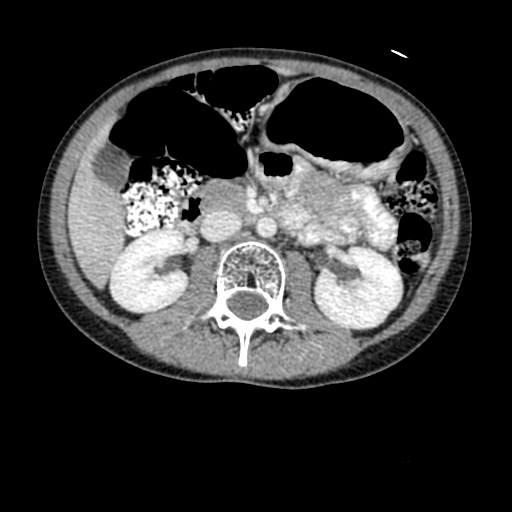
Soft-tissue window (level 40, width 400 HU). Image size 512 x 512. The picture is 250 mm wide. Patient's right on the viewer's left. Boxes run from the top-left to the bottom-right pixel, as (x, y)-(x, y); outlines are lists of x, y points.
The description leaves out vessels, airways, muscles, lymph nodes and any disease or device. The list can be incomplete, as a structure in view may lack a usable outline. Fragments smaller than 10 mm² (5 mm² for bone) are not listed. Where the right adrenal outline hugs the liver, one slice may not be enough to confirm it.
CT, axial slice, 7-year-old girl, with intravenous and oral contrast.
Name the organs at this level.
Liver, gallbladder, right kidney, large intestine, duodenum, pancreas, spinal canal, small intestine, stomach and left kidney.
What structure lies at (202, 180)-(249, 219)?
Pancreas.
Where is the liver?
Outline (116, 111) (119, 113) (118, 120) (91, 173) (115, 189) (124, 218) (125, 242) (110, 264) (102, 291) (88, 280) (73, 257) (67, 233) (67, 210) (84, 149) (96, 130).
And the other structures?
- Gallbladder: (94, 146)-(128, 185)
- Right kidney: outline (162, 229) (174, 230) (187, 241) (187, 249) (183, 255) (171, 261) (165, 268) (168, 273) (183, 268) (186, 288) (174, 300) (154, 311) (127, 309) (112, 297) (109, 290) (114, 265) (134, 241)
- Large intestine: outline (235, 65) (268, 66) (286, 81) (264, 118) (266, 139) (253, 155) (247, 173) (231, 179) (206, 179) (182, 203) (169, 226) (131, 236) (126, 230) (126, 212) (120, 192) (120, 187) (131, 179) (130, 157) (125, 149) (112, 142) (127, 105) (140, 93) (166, 80); outline (414, 147) (424, 150) (433, 165) (441, 199) (441, 225) (437, 244) (421, 276) (411, 279) (402, 275) (396, 263) (396, 219) (376, 197) (375, 192) (404, 154)
- Duodenum: (181, 195)-(202, 227)
- Spinal canal: (228, 291)-(265, 318)
- Small intestine: outline (267, 148) (288, 148) (340, 178) (367, 180) (376, 203) (393, 217) (393, 232) (388, 244) (380, 247) (369, 241) (360, 241) (340, 245) (330, 241) (308, 247) (295, 240) (256, 180) (258, 156)
- Stomach: outline (317, 76) (360, 88) (383, 101) (399, 116) (405, 128) (405, 143) (397, 159) (376, 169) (352, 169) (313, 159) (297, 147) (269, 136) (271, 116) (280, 100) (299, 83)
- Left kidney: outline (359, 246) (383, 255) (395, 269) (402, 285) (401, 294) (391, 309) (368, 327) (350, 325) (326, 314) (316, 300) (314, 283) (316, 268) (325, 265) (332, 270) (342, 286) (357, 286) (354, 268) (345, 257) (340, 258) (338, 254) (345, 249)
- Bones: outline (242, 242) (260, 242) (277, 255) (284, 274) (281, 307) (292, 321) (298, 319) (302, 322) (297, 330) (293, 326) (286, 328) (279, 325) (269, 332) (256, 326) (249, 336) (247, 363) (244, 366) (238, 363) (240, 337) (237, 329) (232, 325) (221, 328) (212, 315) (204, 317) (217, 300) (219, 274) (216, 272) (220, 267) (223, 251) with a hole (240, 289) (255, 289) (261, 293) (269, 304) (268, 309) (249, 321) (234, 315) (227, 308) (225, 300)
- Skin surface: outline (222, 48) (292, 49) (354, 64) (408, 91) (434, 115) (446, 132) (459, 158) (469, 193) (471, 240) (467, 264) (457, 294) (439, 325) (420, 346) (397, 363) (352, 381) (304, 389) (179, 380) (146, 371) (107, 352) (72, 324) (52, 296) (38, 255) (38, 205) (46, 170) (68, 128) (97, 97) (124, 78) (173, 58)